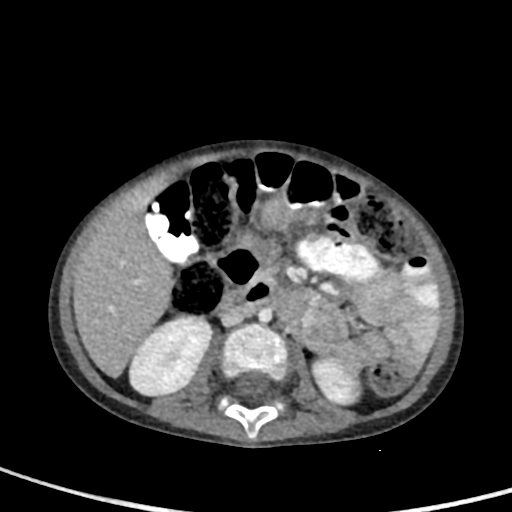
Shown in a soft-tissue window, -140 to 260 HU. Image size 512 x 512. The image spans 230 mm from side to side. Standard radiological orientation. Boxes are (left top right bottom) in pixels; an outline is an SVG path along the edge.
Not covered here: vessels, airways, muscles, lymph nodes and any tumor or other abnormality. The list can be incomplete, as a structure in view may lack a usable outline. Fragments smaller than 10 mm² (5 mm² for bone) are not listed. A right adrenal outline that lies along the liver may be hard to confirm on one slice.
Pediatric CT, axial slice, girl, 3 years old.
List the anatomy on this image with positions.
- Liver: outline M152 182L157 183L147 197L141 215L149 241L169 266L168 295L163 311L138 340L122 371L113 377L93 361L78 331L73 297L76 267L88 238L105 214L122 198Z
- Right kidney: outline M184 315L204 319L212 331L209 344L195 373L184 387L167 395L148 396L137 392L128 379L130 362L136 349L154 329Z
- Small intestine: outline M183 171L186 172L189 190L190 228L200 250L185 261L173 266L150 239L143 214L146 202L156 188L167 178Z; outline M264 150L312 160L363 184L365 190L349 204V222L357 238L375 255L396 263L422 253L430 258L438 285L440 321L433 346L417 374L405 361L379 357L368 364L360 377L342 359L311 354L278 318L288 296V288L273 276L263 275L248 285L229 289L226 277L214 264L213 257L233 235L254 219L259 173L253 153Z with a hole M291 265H302L328 278L338 287L340 294L334 297L306 284L290 281L285 276V269Z
- Large intestine: outline M237 153H249L255 160L257 199L251 221L234 233L212 257L227 286L209 317L171 314L169 298L174 272L202 250L192 228L188 172L206 160Z; outline M366 192H379L385 195L408 218L421 239L422 251L403 261H391L376 254L363 243L352 226L350 206L355 199Z; (366 359 414 397)
- Duodenum: (217 276 287 316)
- Left kidney: (310 357 362 406)
- Bones: outline M224 400L230 405L236 404L250 410L262 406H272L277 403L281 404L282 407L272 419L262 424L255 434L250 436L246 433L244 426L237 419L229 416L226 413V410L222 405V402Z; (224 325 285 377)
- Skin surface: outline M230 140L295 144L348 161L404 196L441 238L461 288L463 339L457 363L444 388L426 408L408 421L382 433L345 441L263 449L231 447L163 433L122 419L90 399L63 369L50 337L48 301L56 262L76 224L108 192L151 164L184 150Z